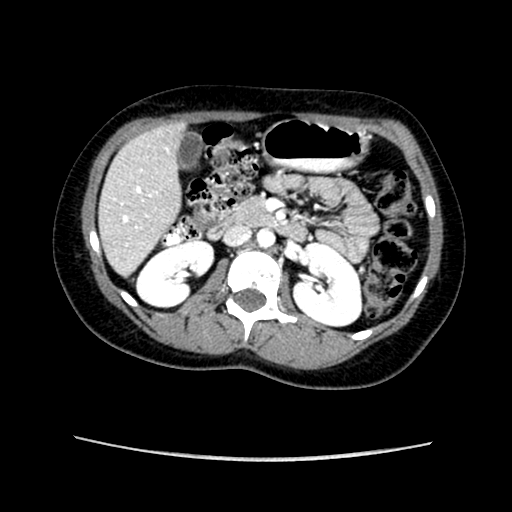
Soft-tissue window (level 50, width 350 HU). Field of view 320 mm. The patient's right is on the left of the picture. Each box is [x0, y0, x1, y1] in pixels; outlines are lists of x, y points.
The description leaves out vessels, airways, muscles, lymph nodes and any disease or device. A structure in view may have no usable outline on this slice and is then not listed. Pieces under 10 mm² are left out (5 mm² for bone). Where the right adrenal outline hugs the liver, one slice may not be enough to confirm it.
CT, axial slice, 10-year-old female, IV and oral contrast given.
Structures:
[{"structure": "liver", "location": ["outline 171,123 187,124 177,138 174,152 180,205 145,257 125,276 112,266 102,243 98,223 102,188 115,156 125,144 148,130"]},
{"structure": "right kidney", "location": ["outline 189,241 202,241 209,244 213,252 213,259 209,267 198,276 188,267 185,268 181,281 189,289 187,296 181,302 165,307 152,305 141,298 137,292 136,281 149,260 167,248"]},
{"structure": "large intestine", "location": ["outline 221,121 229,122 235,135 256,151 260,168 253,180 255,189 224,216 209,218 199,237 167,245 162,241 164,235 178,217 192,211 184,202 188,182 192,178 203,178 212,171 204,155 202,130 208,124", "outline 395,169 405,171 412,198 419,207 414,216 404,216 412,227 412,234 405,243 417,251 417,264 407,276 397,299 377,317 369,319 365,314 367,300 363,288 371,261 371,248 384,228 382,212 374,201 382,186 383,177"]},
{"structure": "gallbladder", "location": ["outline 189,132 194,132 201,136 201,146 196,162 192,166 185,168 180,165 178,160 178,143 181,137"]},
{"structure": "duodenum", "location": ["outline 228,216 231,217 232,223 217,239 209,239 206,235 208,230 220,223", "outline 291,224 298,224 303,226 307,230 305,238 302,241 283,235 279,233 276,229 277,226 287,227"]},
{"structure": "pancreas", "location": ["outline 252,196 263,197 265,201 264,208 273,216 275,220 273,224 268,226 252,226 237,223 234,220 233,214 236,208 244,200"]},
{"structure": "spinal canal", "location": ["outline 243,290 257,291 263,296 264,303 260,307 253,310 247,310 243,308 235,301 235,295"]},
{"structure": "small intestine", "location": ["outline 271,174 335,177 353,182 378,217 378,229 368,239 365,257 354,263 336,248 319,241 315,236 317,228 342,230 339,217 346,207 342,198 337,205 330,207 308,189 288,189 284,193 273,193 261,184 263,178"]},
{"structure": "stomach", "location": ["outline 293,119 358,131 368,139 368,150 354,167 332,173 306,172 277,165 265,155 262,138 272,125"]},
{"structure": "left kidney", "location": ["outline 311,243 320,243 332,248 355,270 359,281 361,308 359,315 351,323 341,326 321,323 307,315 296,303 293,287 297,283 303,282 314,287 325,280 318,269 303,265 298,260 304,247"]},
{"structure": "bones", "location": ["[90, 232, 98, 251]", "[121, 292, 136, 306]", "outline 244,251 264,253 277,264 280,270 280,279 276,292 278,298 277,308 282,313 296,318 293,322 281,322 276,317 256,320 252,324 247,338 245,338 242,321 228,312 226,302 230,298 244,311 252,312 266,303 266,296 253,286 233,291 228,284 231,265", "[352, 330, 371, 339]", "[414, 277, 426, 296]", "[426, 196, 434, 216]"]},
{"structure": "skin surface", "location": ["outline 195,84 368,92 401,105 423,127 459,203 465,234 465,263 459,291 449,314 424,349 402,371 368,387 331,390 297,387 242,369 177,369 116,349 94,334 79,318 62,288 52,252 54,217 66,178 90,139 121,110 152,94"]}]